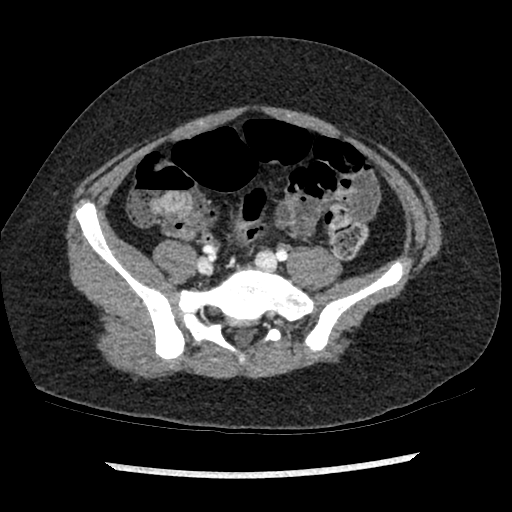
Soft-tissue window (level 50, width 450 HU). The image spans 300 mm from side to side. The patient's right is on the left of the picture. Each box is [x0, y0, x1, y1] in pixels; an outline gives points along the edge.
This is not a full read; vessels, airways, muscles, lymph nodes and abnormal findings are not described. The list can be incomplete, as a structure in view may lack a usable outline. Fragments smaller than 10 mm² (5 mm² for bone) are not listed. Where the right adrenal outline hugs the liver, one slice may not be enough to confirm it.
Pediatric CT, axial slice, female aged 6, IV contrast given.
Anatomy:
[{"structure": "small intestine", "location": ["[207, 204, 223, 226]", "outline 321,134 352,143 368,158 378,177 380,203 374,217 368,221 352,217 344,201 332,200 323,207 315,233 293,236 276,227 274,207 284,189 286,171 311,159 314,142"]},
{"structure": "large intestine", "location": ["outline 255,116 276,118 307,129 312,137 310,156 307,161 285,167 261,163 254,178 233,193 214,193 198,184 207,200 205,221 216,238 214,242 175,239 164,235 157,223 150,228 140,228 129,221 124,203 131,188 134,167 142,155 159,149 187,174 170,156 171,145 176,139 219,125 239,129 246,119", "[234, 186, 268, 246]", "[322, 202, 368, 260]"]},
{"structure": "bones", "location": ["outline 85,203 94,206 106,245 118,263 135,280 158,291 168,301 174,322 184,339 183,350 178,356 165,359 156,353 154,328 147,306 125,278 92,247 83,234 75,213", "outline 249,269 278,277 301,291 312,301 312,310 292,320 274,310 266,310 254,319 237,320 219,307 206,303 198,307 193,315 206,327 219,325 222,337 234,350 208,339 195,339 185,324 178,304 181,292 209,291 237,272", "[265, 329, 280, 340]", "outline 396,262 401,264 402,274 395,283 368,294 344,310 332,326 326,344 320,350 312,350 306,344 306,338 318,323 321,312 329,303 354,294 369,286 380,278"]},
{"structure": "skin surface", "location": ["outline 235,36 280,36 320,42 356,54 378,66 404,86 431,114 451,142 473,184 499,260 501,296 497,321 486,347 469,367 411,405 366,421 324,429 252,430 186,426 108,413 58,399 43,391 26,367 1,298 1,226 64,133 107,88 162,54 197,42"]}]